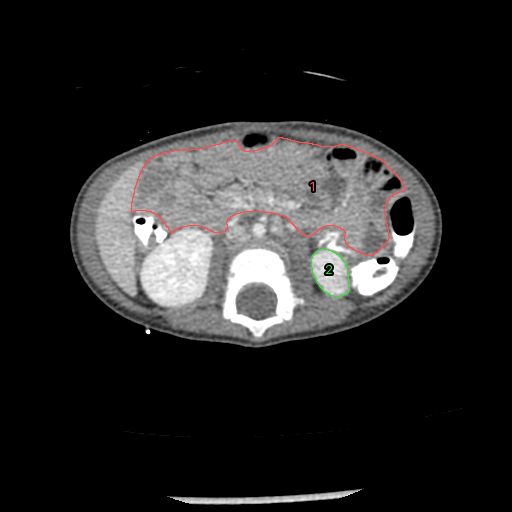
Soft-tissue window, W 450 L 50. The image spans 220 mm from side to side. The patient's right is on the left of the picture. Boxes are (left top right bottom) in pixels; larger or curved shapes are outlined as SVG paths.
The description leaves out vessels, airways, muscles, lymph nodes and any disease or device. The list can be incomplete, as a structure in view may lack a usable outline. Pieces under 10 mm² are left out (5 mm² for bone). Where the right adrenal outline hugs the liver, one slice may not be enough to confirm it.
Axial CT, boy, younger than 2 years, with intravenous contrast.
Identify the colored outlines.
1: small intestine
2: left kidney
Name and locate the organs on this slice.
- Liver: outline M135 163H139L141 167L135 178L128 212L136 289L133 297L114 281L104 266L95 235V220L98 206L108 187L124 170Z
- Small intestine: outline M278 137L321 146L348 145L381 159L399 177L405 189L391 196L385 205L389 238L377 252L366 255L352 249L345 243V233L339 227L327 225L306 236L285 216L270 212L237 213L227 220V228L222 232L188 225L171 233L156 214L145 210L131 211L138 176L151 157L229 140H236L245 151L256 150L270 145Z
- Large intestine: (131 212 168 262); (240 130 273 149); outline M402 193L410 196L415 211L416 234L412 248L387 288L369 296L358 295L351 287L347 260L330 247L313 248V238L326 227L336 228L342 232L343 243L350 250L367 257L376 255L391 238L386 213L387 205L393 197Z
- Right kidney: outline M187 228L203 231L212 241L205 289L201 297L189 305L182 307L159 305L142 288L140 283L142 264L146 256L160 243Z
- Left kidney: (311 249 349 296)
- Bones: outline M248 249H265L277 254L283 263L284 275L289 280L293 296L302 300L294 305L289 319L267 327L259 336L255 335L247 326L233 322L223 315L228 279L233 275L230 271L231 264L237 255Z with a hole M253 281L266 283L276 293L277 314L275 316L256 321L236 312L235 297L237 292L243 285Z
- Skin surface: outline M228 122L251 125L276 122L331 124L368 136L396 152L423 177L439 208L441 237L425 278L402 301L370 321L328 335L259 347L170 335L135 323L111 309L88 286L72 251L70 222L84 183L97 168L127 150L178 132Z